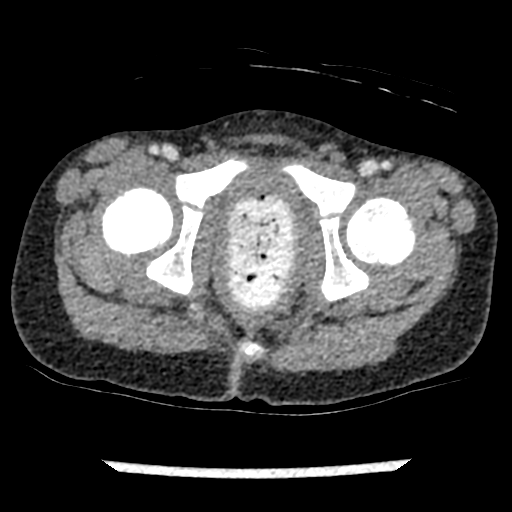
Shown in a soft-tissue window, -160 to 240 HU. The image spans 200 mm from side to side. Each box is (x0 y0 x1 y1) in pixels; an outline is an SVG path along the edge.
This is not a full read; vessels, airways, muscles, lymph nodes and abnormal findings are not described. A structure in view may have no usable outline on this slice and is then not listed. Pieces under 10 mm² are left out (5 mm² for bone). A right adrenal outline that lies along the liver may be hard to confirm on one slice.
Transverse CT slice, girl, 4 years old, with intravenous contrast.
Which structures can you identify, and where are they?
The right femoral head is at outline M136 188L152 190L165 199L171 210V230L163 241L149 249L123 252L113 248L106 241L103 232V216L112 202L129 190Z. The rectum is at outline M256 189L276 190L289 195L301 215L302 235L297 272L286 302L271 317L245 321L229 310L220 295L216 279V236L226 205L237 195Z. The urinary bladder is at outline M258 158L276 160L282 165L287 174V181L283 187L247 188L242 185L240 177L246 167L247 162Z. Left femoral head: outline M376 198H384L398 203L404 209L413 230L414 241L411 250L397 263L365 261L352 251L349 244L348 225L351 218L367 201Z. Other bones: outline M185 205L194 211H200L202 216L191 252L190 267L193 283L190 290L186 294H183L148 277L146 269L153 260L177 243L183 222L182 207Z; outline M230 159L243 162L246 167L238 172L221 191L208 196L201 208L187 201H182L178 197L175 187L176 178L179 175L213 168Z; (243 344 260 354); outline M292 165H301L318 175L348 182L354 186V193L345 208L341 212H332L325 217L339 218L337 232L343 252L368 277V284L364 289L335 300L325 297L321 285L325 274L326 258L322 227L319 222L325 217L320 214L318 205L300 189L293 176L284 170L285 167Z. The skin surface is at outline M257 109L301 114L379 144L435 158L462 171L485 191L497 219V248L487 321L470 355L453 370L414 385L344 403L312 407H281L260 398L245 401L236 396L220 403L193 401L186 396H160L73 379L40 363L26 348L16 328L11 306V283L30 206L54 166L77 147L109 134L184 127Z.